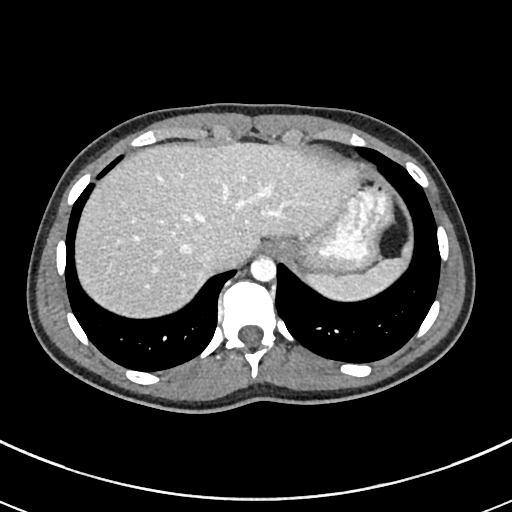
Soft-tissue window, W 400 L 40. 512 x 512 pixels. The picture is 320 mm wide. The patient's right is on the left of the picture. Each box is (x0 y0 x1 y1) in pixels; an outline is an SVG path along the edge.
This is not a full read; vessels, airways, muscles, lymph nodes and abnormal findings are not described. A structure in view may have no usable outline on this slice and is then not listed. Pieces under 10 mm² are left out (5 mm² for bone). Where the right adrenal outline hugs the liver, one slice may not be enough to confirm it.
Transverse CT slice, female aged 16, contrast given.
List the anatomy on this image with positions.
| Structure | Location |
|---|---|
| Vertebral canal | (238 325 262 347) |
| Right lung | outline M89 186L91 189L79 213L73 237V266L83 293L100 308L129 320L162 318L186 307L214 276L233 273L217 294L213 334L190 359L153 371L126 367L104 354L76 318L66 284V237L72 209Z; area 32.3 cm² |
| Left lung | outline M361 149L374 150L398 164L421 187L435 223L439 275L433 301L414 333L388 355L356 362L325 357L302 344L278 313L276 290L278 267L283 265L303 284L328 300L362 302L388 289L410 267L415 246L410 210L378 165L365 157Z; area 48.4 cm² |
| Esophagus | (258 239 278 258); area 1.3 cm² |
| Liver | outline M174 143L204 149L251 143L306 151L327 160L350 164L355 171L354 181L342 206L316 233L309 236L263 235L247 259L208 275L191 298L177 309L154 317L123 315L98 303L80 280L75 248L82 212L98 183L117 165L142 150Z; area 125.9 cm² |
| Spleen | outline M408 240L412 242V252L407 267L391 284L368 298L353 301L335 300L314 289L303 277L305 273H363L381 260L399 258L402 255V247Z; area 10.5 cm² |
| Stomach | outline M356 172L378 179L389 190L394 201L395 220L379 241L381 258L359 273H323L309 271L283 257L279 245L284 238L314 236L339 212L354 186Z; area 24.6 cm² |
| Bone | (56 241 65 274); outline M69 313L73 315L85 334L87 339L86 344L83 343L72 331L67 320V315Z; outline M86 174L89 175L88 183L75 200L70 204L68 203V196L70 190L75 183Z; (126 370 158 384); (132 131 155 145); (201 328 222 357); outline M243 281L257 284L267 291L272 300L275 323L277 324L281 321L291 339H288L276 324L272 331L274 336L272 344L270 346L265 345L261 342L264 336L262 328L255 324H247L243 325L237 332V337L243 345L241 347H226L228 339L224 335L222 326L224 320L223 296L234 284Z; outline M263 349H265V351L258 360L257 373L253 377L251 374L252 367L246 359L245 355L247 353L253 354Z; (341 364 370 376); (350 134 364 145); outline M408 162L417 166L423 172L427 179V185H421L410 174L406 167V164Z; outline M436 301L439 304L438 314L436 318L423 334L418 335L423 321L428 314L430 308Z; (438 227 448 259) |
| Body surface (skin) | outline M221 102L352 110L398 129L432 160L461 214L475 269L474 299L467 323L456 341L435 362L387 389L346 401L309 405L259 401L224 411L182 413L142 405L97 389L66 371L45 351L28 316L26 283L40 222L67 167L94 140L126 120L155 110Z |